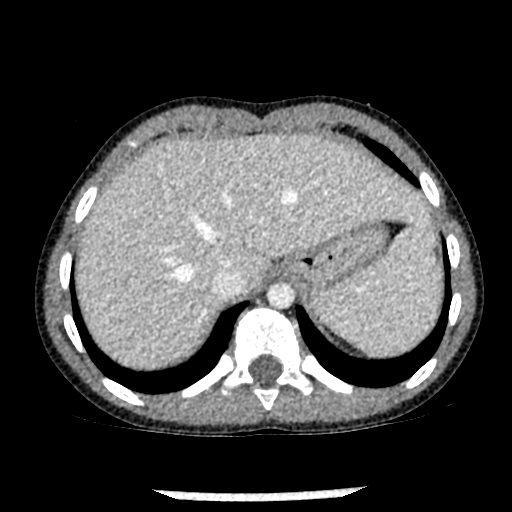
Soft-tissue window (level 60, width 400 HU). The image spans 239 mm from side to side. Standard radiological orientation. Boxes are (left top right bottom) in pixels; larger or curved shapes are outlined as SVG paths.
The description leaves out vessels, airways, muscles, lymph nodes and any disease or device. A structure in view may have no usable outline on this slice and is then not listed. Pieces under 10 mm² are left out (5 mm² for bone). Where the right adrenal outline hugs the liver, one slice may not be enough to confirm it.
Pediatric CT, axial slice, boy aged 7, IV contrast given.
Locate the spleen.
Outline M407 227L425 232L435 246L443 287L439 312L428 333L411 348L393 355H370L325 324L312 308L311 296L375 263Z.
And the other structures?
Spinal canal: (249 356 281 383)
Right lung: outline M240 305L242 309L235 317L225 348L215 364L204 375L188 385L158 393L139 391L109 377L90 356L75 318L77 311L89 339L112 364L136 374H154L174 370L187 364L210 339L221 316Z
Left lung: outline M446 301L445 325L435 350L410 375L388 385H359L331 373L318 360L306 342L298 320V312L301 309L324 340L349 358L364 362H384L407 356L421 346L436 329L445 310Z; outline M369 140L387 149L406 168V170L413 180L412 181L405 175H403L373 151L366 143Z
Liver: outline M268 133H310L365 152L423 201L436 236L432 237L409 221L375 220L346 227L275 259L264 280L253 291L246 289L241 271H219L212 278L211 294L226 305L193 353L173 365L150 370L133 369L113 360L93 339L74 285L78 236L102 189L136 152L156 140L186 135L235 139Z
Stomach: outline M375 222H381L388 227L385 247L376 260L309 293H302L285 279L282 262L290 254L324 242L349 228Z
Skeleton: (60 254 71 286); (64 316 81 349); (76 188 95 221); (104 379 141 404); outline M257 308L274 310L287 319L294 328L300 357H313L322 368L347 384L351 390L348 393L335 391L306 373L311 389L304 393L293 385L280 383L278 379L283 371L281 361L270 353H262L248 364L250 382L228 387L223 376L199 393L184 396L183 392L206 376L223 356L234 355L238 324L247 313Z; (256 390 277 408); (407 360 435 387); (420 173 439 204); (446 236 459 265); (449 294 461 323)
Outer skin contour: outline M194 96L250 102L302 96H335L354 100L393 119L428 155L457 199L473 234L482 271L483 305L476 333L465 356L446 383L426 402L388 423L353 431L293 434L262 430L225 436L180 435L139 429L109 415L84 397L60 372L43 344L35 314L36 273L52 222L78 177L112 134L150 108Z